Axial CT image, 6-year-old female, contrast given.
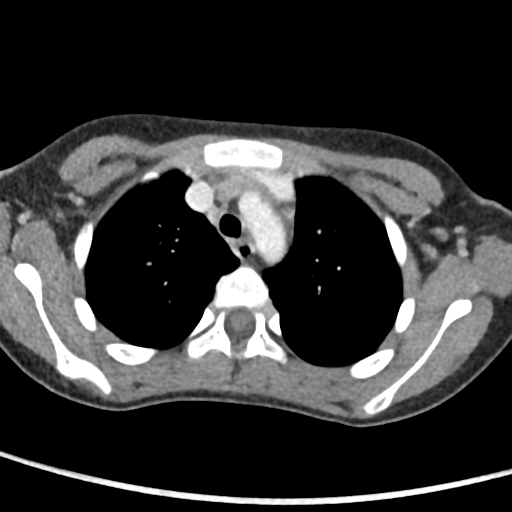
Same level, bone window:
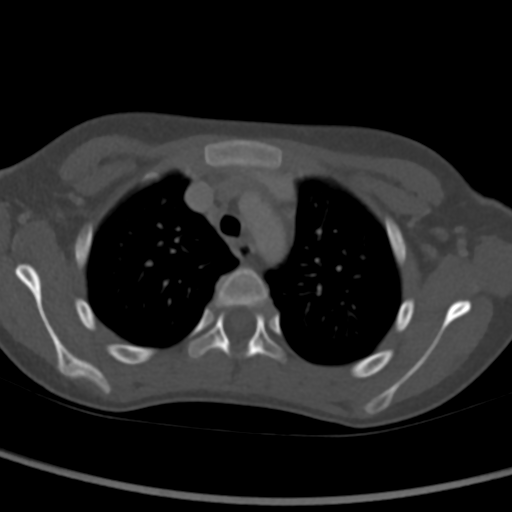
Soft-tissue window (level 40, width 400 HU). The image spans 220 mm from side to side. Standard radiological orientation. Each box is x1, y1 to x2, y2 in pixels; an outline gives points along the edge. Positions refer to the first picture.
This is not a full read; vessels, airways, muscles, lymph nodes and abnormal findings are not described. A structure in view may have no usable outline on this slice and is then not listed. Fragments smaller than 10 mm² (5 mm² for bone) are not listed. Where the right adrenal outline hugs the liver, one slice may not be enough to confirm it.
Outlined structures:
| Label | Position |
|---|---|
| Spinal canal | x1=225 y1=310 x2=253 y2=338 |
| Right lung | outline [174, 172, 188, 180, 183, 192, 185, 205, 209, 223, 238, 263, 217, 278, 199, 320, 180, 341, 168, 347, 137, 345, 121, 337, 97, 317, 88, 300, 86, 268, 94, 235, 111, 211, 130, 194] |
| Left lung | outline [310, 178, 345, 190, 374, 216, 385, 231, 399, 274, 401, 300, 391, 326, 370, 353, 340, 365, 308, 361, 288, 344, 280, 325, 280, 311, 265, 279, 265, 272, 277, 268, 290, 253, 296, 234, 298, 185] |
| Thymus | outline [235, 175, 244, 175, 251, 177, 257, 180, 262, 185, 262, 187, 260, 189, 252, 186, 247, 187, 232, 197, 222, 199, 217, 193, 217, 188, 219, 184, 225, 179] |
| Esophagus | x1=233 y1=241 x2=254 y2=260 |
| Bones | outline [18, 264, 29, 264, 38, 273, 41, 281, 42, 307, 49, 324, 69, 352, 77, 358, 90, 363, 102, 373, 110, 387, 109, 392, 106, 393, 97, 384, 86, 377, 70, 377, 58, 369, 55, 347, 39, 314, 34, 297, 14, 273]; x1=75 y1=225 x2=91 y2=267; x1=75 y1=298 x2=95 y2=330; x1=107 y1=344 x2=153 y2=364; outline [222, 312, 224, 315, 223, 329, 230, 343, 230, 354, 228, 355, 221, 350, 212, 348, 207, 350, 198, 357, 192, 357, 188, 352, 188, 347, 190, 343, 209, 331, 215, 325, 218, 316]; x1=192 y1=308 x2=213 y2=334; x1=204 y1=140 x2=281 y2=168; x1=215 y1=268 x2=267 y2=307; outline [257, 313, 263, 315, 266, 333, 269, 338, 281, 349, 283, 355, 280, 360, 261, 354, 256, 354, 248, 357, 244, 354, 247, 349, 247, 343, 256, 330, 255, 315]; x1=269 y1=314 x2=280 y2=334; outline [387, 349, 392, 350, 392, 356, 389, 361, 379, 371, 367, 377, 356, 377, 352, 374, 351, 369, 357, 363, 379, 351]; outline [460, 299, 469, 300, 471, 303, 470, 310, 467, 313, 456, 318, 444, 329, 439, 340, 424, 362, 397, 388, 391, 400, 384, 408, 372, 413, 367, 412, 365, 406, 399, 380, 424, 354, 437, 335, 447, 309, 452, 303]; x1=385 y1=218 x2=406 y2=263; x1=396 y1=298 x2=414 y2=331 |
| Skin surface | outline [136, 112, 368, 128, 402, 136, 430, 149, 477, 191, 510, 205, 510, 346, 469, 384, 439, 405, 406, 419, 367, 427, 343, 425, 280, 409, 211, 401, 180, 401, 130, 410, 104, 410, 71, 401, 45, 388, 2, 355, 0, 349, 1, 167, 26, 158, 82, 123, 103, 116] |